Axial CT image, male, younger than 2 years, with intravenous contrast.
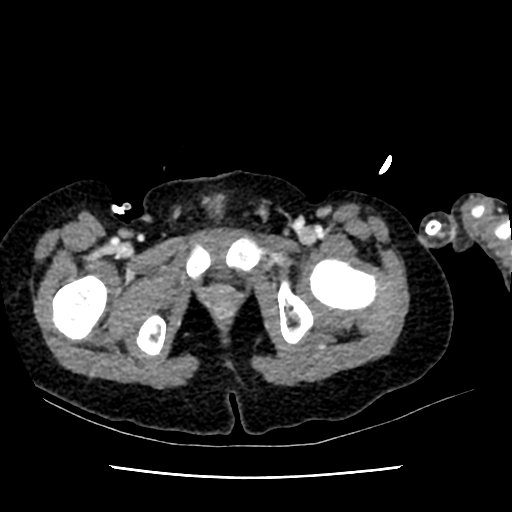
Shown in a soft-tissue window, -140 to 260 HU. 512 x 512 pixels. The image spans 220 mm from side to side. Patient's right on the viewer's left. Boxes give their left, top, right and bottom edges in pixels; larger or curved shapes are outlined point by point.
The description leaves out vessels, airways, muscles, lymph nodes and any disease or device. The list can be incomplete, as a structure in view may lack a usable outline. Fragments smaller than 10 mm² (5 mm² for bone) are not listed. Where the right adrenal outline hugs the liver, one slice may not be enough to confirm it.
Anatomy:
| Label | Position |
|---|---|
| Urinary bladder | left=210, top=263, right=237, bottom=280 |
| Rectum | left=214, top=304, right=234, bottom=321 |
| Prostate | left=205, top=283, right=236, bottom=306 |
| Right proximal femur | outline (87, 276) (97, 279) (104, 286) (106, 292) (105, 305) (90, 332) (80, 339) (73, 339) (65, 335) (56, 326) (52, 313) (53, 299) (61, 288) |
| Left proximal femur | outline (325, 258) (339, 260) (370, 275) (374, 279) (375, 293) (365, 306) (356, 309) (336, 307) (326, 303) (312, 291) (311, 274) (313, 268) (319, 261) |
| Other bones | left=136, top=315, right=165, bottom=355; left=186, top=246, right=210, bottom=277; left=226, top=238, right=262, bottom=270; left=277, top=282, right=313, bottom=343; left=425, top=220, right=440, bottom=235; left=472, top=206, right=483, bottom=217; left=495, top=221, right=508, bottom=239 |
| Outer skin contour | outline (220, 170) (247, 170) (274, 176) (292, 184) (313, 202) (342, 190) (361, 192) (413, 218) (441, 210) (472, 194) (487, 196) (510, 210) (507, 214) (511, 229) (510, 277) (478, 251) (459, 249) (446, 254) (443, 270) (453, 304) (453, 321) (445, 350) (418, 379) (345, 419) (315, 421) (259, 435) (235, 431) (213, 437) (196, 437) (103, 419) (47, 393) (30, 374) (1, 306) (4, 302) (0, 271) (1, 232) (35, 202) (68, 184) (84, 180) (102, 184) (111, 195) (112, 214) (128, 222) (141, 215) (144, 197) (157, 186) |